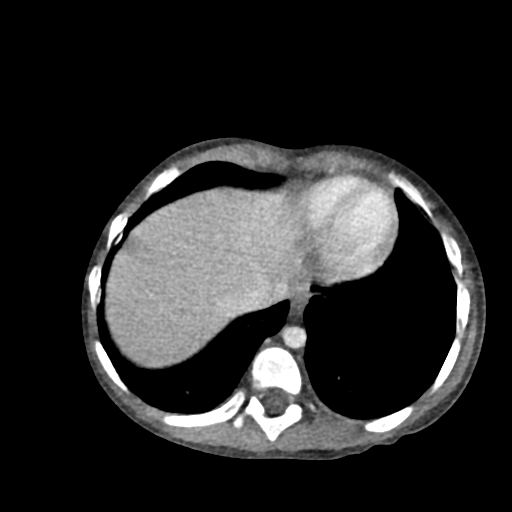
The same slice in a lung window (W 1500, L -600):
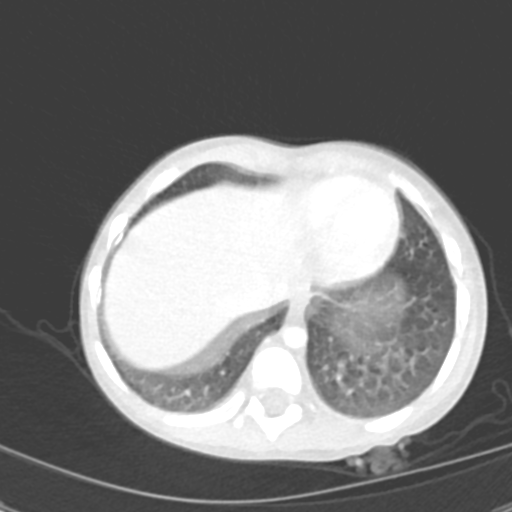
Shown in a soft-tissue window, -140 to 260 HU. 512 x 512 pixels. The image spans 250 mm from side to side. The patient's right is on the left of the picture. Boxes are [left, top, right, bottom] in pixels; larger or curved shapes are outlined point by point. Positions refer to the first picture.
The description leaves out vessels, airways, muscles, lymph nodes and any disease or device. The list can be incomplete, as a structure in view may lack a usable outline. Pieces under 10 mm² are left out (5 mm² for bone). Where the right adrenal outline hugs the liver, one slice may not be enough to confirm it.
Axial CT image, girl, 5 years old, contrast given.
Anatomy:
[{"structure": "right lung", "location": ["outline 278,305 285,306 287,310 281,326 261,340 231,390 208,409 201,411 171,411 143,399 120,376 104,343 105,338 119,360 138,370 171,374 195,372 214,364 219,359 220,351 231,340 240,332 263,322 270,309", "outline 207,162 230,164 241,172 253,173 259,176 269,175 274,177 276,181 268,185 256,185 253,187 250,185 238,185 228,181 216,183 210,187 196,189 170,201 166,201 146,213 134,225 129,225 131,218 154,195 189,170"], "area": "area 19.8 cm²"},
{"structure": "liver", "location": ["outline 224,188 252,193 281,193 288,197 286,225 289,250 296,266 309,281 309,289 235,316 185,359 156,368 139,365 120,349 108,322 107,284 114,258 128,235 151,215 185,198"], "area": "area 58.7 cm²"},
{"structure": "vertebral canal", "location": ["[263, 392, 285, 413]"]},
{"structure": "esophagus", "location": ["[287, 301, 303, 322]"]},
{"structure": "heart", "location": ["outline 341,173 362,176 384,188 395,205 397,228 391,249 375,270 353,279 323,283 309,277 294,257 288,211 292,197 302,184"], "area": "area 23.3 cm²"},
{"structure": "left lung", "location": ["outline 398,192 415,207 441,243 455,285 455,328 437,374 417,397 384,415 354,417 333,409 312,383 306,366 308,331 305,315 315,297 329,300 333,292 363,284 383,267 402,234 400,207 396,200"], "area": "area 48.5 cm²"},
{"structure": "bone", "location": ["[89, 268, 100, 304]", "outline 97,342 100,344 105,352 125,389 118,385 110,377 102,365 96,351", "[108, 215, 126, 245]", "[148, 169, 178, 193]", "outline 240,392 243,395 241,403 234,414 224,421 204,426 187,427 171,425 164,420 166,416 187,416 210,412 221,407", "[234, 417, 241, 426]", "outline 252,397 255,397 261,404 263,408 262,415 265,418 276,418 283,415 287,408 292,404 297,405 301,409 300,417 296,421 281,430 276,437 273,440 271,440 254,417 246,412 246,408", "[252, 348, 300, 393]", "outline 405,408 411,408 411,411 396,426 385,431 371,431 366,428 367,424 386,416 389,416", "outline 394,179 397,179 413,188 426,205 429,213 418,202 413,199 401,186 397,184 394,181", "outline 456,339 459,343 459,349 455,361 445,379 435,389 434,385 438,375", "[443, 236, 462, 273]", "[457, 282, 469, 327]"]},
{"structure": "body surface (skin)", "location": ["outline 232,137 287,147 346,143 378,150 421,176 453,211 473,246 481,270 485,326 479,356 466,386 434,422 391,443 340,458 243,459 206,453 168,441 136,423 103,389 86,352 81,300 86,270 104,225 128,193 165,158 198,142"]}]